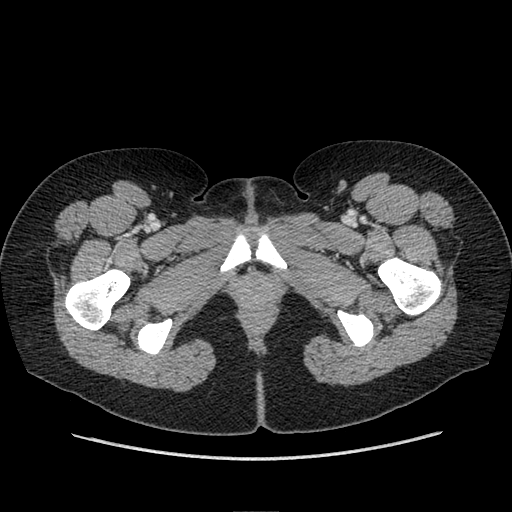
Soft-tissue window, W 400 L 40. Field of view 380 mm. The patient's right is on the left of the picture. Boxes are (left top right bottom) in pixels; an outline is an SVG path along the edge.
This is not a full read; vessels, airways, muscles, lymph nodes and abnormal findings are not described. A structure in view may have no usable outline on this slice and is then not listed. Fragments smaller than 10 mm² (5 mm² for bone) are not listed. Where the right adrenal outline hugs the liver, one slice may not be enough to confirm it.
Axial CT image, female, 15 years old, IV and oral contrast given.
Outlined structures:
Right proximal femur: (65 269 130 329). The left proximal femur is at (378 258 439 315). Other bones: (137 319 172 354); outline M240 235L243 236L249 246L250 258L235 265L232 268L225 271H221L220 267L228 256L237 237Z; outline M263 235H265L268 238L280 257L286 263L285 268L278 267L256 257L259 239Z; (337 310 373 346). Skin surface at outline M356 140L407 142L442 155L475 183L496 213L510 240V292L493 349L480 367L370 421L312 433L258 429L244 435H193L134 423L43 381L28 369L14 338L2 297L0 250L25 201L57 168L75 158L102 150L161 148L188 157L216 182L256 176L284 179L290 177L312 153L326 146Z.